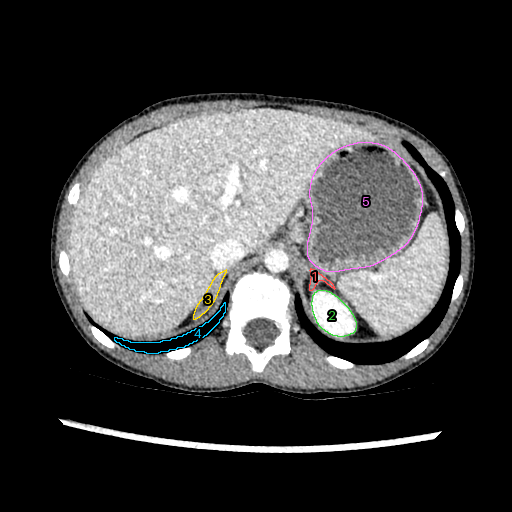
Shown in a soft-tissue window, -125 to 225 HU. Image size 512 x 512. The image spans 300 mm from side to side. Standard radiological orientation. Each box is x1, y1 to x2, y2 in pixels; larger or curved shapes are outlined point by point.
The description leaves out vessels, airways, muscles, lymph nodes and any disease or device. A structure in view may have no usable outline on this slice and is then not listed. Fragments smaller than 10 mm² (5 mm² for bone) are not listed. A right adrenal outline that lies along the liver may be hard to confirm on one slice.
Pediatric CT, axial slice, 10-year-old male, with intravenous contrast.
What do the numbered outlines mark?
1: left adrenal
2: left kidney
3: right adrenal
4: right lung
5: stomach
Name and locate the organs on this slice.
| Organ or tissue | Where |
|---|---|
| Vertebral canal | outline [255, 319, 266, 319, 275, 325, 276, 333, 271, 340, 267, 342, 257, 342, 249, 339, 246, 336, 244, 332, 246, 324, 251, 320] |
| Right lung | outline [224, 302, 225, 312, 219, 322, 206, 335, 184, 347, 178, 347, 176, 349, 170, 349, 168, 351, 161, 351, 158, 353, 146, 353, 143, 351, 135, 351, 133, 349, 129, 349, 114, 340, 114, 337, 117, 337, 131, 342, 159, 342, 162, 340, 169, 340, 171, 338, 181, 336, 207, 322, 220, 309] |
| Left lung | outline [408, 146, 417, 151, 423, 163, 445, 183, 449, 191, 453, 201, 453, 220, 459, 233, 459, 272, 453, 282, 451, 296, 439, 324, 424, 339, 390, 361, 355, 363, 330, 353, 314, 339, 299, 317, 298, 303, 309, 323, 321, 335, 334, 342, 344, 344, 390, 342, 410, 332, 429, 316, 442, 296, 450, 271, 450, 236, 442, 198, 429, 177, 427, 169, 412, 154] |
| Liver | outline [251, 108, 286, 110, 327, 118, 357, 127, 377, 139, 351, 141, 330, 151, 315, 166, 291, 211, 255, 251, 250, 252, 235, 238, 217, 242, 209, 254, 213, 275, 196, 304, 176, 325, 148, 335, 124, 334, 106, 326, 79, 299, 70, 261, 72, 223, 92, 178, 120, 149, 153, 130, 196, 116] |
| Spleen | outline [431, 212, 437, 213, 441, 220, 445, 242, 445, 267, 439, 290, 428, 309, 415, 322, 395, 333, 381, 335, 354, 308, 339, 289, 337, 281, 351, 272, 376, 272, 383, 263, 401, 254, 413, 242] |
| Stomach | outline [357, 142, 384, 145, 403, 159, 420, 184, 421, 212, 411, 238, 395, 253, 370, 266, 325, 271, 315, 266, 307, 256, 312, 223, 310, 183, 316, 168, 328, 155] |
| Pancreas | x1=290 y1=222 x2=305 y2=242 |
| Right adrenal | outline [226, 269, 226, 272, 222, 279, 214, 301, 204, 313, 199, 317, 193, 319, 195, 308, 206, 292, 212, 280, 218, 273] |
| Left adrenal | x1=309 y1=268 x2=335 y2=290 |
| Left kidney | outline [317, 290, 326, 290, 331, 292, 349, 308, 356, 321, 356, 328, 353, 333, 344, 336, 332, 335, 318, 325, 311, 305, 312, 295] |
| Bone | x1=59 y1=252 x2=70 y2=275; x1=67 y1=184 x2=80 y2=204; x1=91 y1=327 x2=114 y2=347; x1=167 y1=348 x2=190 y2=360; outline [254, 273, 278, 279, 289, 293, 286, 314, 289, 324, 290, 350, 286, 354, 273, 355, 261, 371, 255, 371, 252, 368, 252, 363, 244, 353, 229, 354, 226, 350, 230, 332, 232, 295, 236, 285, 246, 275] with a hole [259, 316, 274, 319, 282, 329, 274, 344, 260, 354, 245, 344, 245, 338, 241, 332, 247, 320]; x1=327 y1=356 x2=352 y2=369; x1=406 y1=340 x2=428 y2=358; x1=453 y1=276 x2=463 y2=299; x1=456 y1=210 x2=464 y2=231 |
| Body surface (skin) | outline [216, 92, 309, 98, 371, 110, 411, 127, 442, 153, 469, 211, 473, 261, 469, 290, 461, 311, 444, 340, 425, 360, 383, 385, 351, 393, 293, 393, 264, 385, 250, 385, 229, 391, 192, 394, 155, 383, 116, 365, 83, 337, 58, 294, 50, 261, 54, 213, 68, 177, 99, 139, 131, 116, 170, 98] |